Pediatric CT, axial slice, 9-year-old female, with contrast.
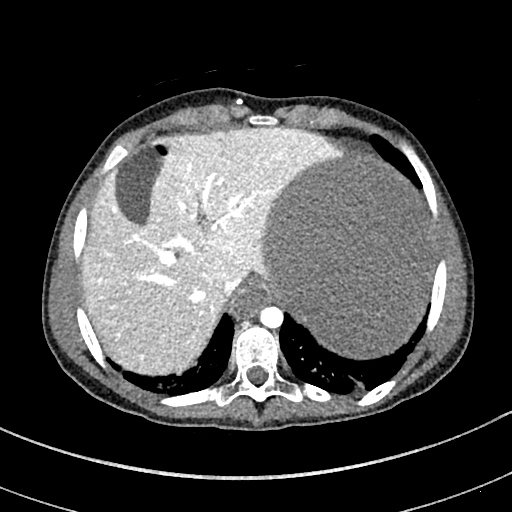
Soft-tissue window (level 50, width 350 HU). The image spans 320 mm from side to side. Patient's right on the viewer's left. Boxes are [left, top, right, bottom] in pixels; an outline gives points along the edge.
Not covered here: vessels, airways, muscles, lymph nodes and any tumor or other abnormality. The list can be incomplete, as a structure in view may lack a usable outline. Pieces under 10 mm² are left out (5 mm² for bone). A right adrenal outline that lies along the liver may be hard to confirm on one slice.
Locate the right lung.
Outline 128,372 136,374 142,378 153,378 155,381 153,385 154,387 152,389 145,389 133,383 125,376; [173, 386, 181, 393]; outline 224,316 226,316 233,325 231,347 229,349 229,356 224,369 212,383 196,391 191,388 194,386 191,385 188,380 188,389 184,392 185,382 179,381 178,379 189,371 193,374 197,374 200,371 202,367 202,355 208,347.
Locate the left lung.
Outline 286,317 306,330 315,343 330,354 354,362 369,362 392,356 399,362 399,367 390,377 371,388 366,387 363,379 351,373 343,373 341,378 344,380 347,377 352,384 351,388 344,393 337,391 335,385 333,390 328,388 338,380 332,371 330,378 317,367 308,369 308,372 318,374 323,378 326,386 324,388 309,383 292,370 280,346 280,331; outline 373,136 378,136 382,138 401,154 412,168 414,173 413,175 408,176 387,159 385,159 378,152 378,150 372,143 371,138.
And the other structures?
Liver: outline 250,128 311,132 320,135 343,154 309,164 276,196 262,225 265,271 251,271 241,278 223,282 225,303 207,342 192,362 163,374 126,369 110,357 98,339 84,283 88,229 106,177 113,172 114,200 120,213 131,224 143,227 150,219 153,186 179,138
Gallbladder: outline 145,144 152,146 160,156 162,167 151,185 147,221 145,224 140,225 130,221 117,204 115,172 118,165 136,147
Large intestine: [153, 138, 172, 157]
Esophagus: outline 251,275 257,276 267,285 271,292 272,300 256,316 247,320 240,320 236,318 232,312 230,299 238,286 248,276
Spinal canal: [249, 367, 265, 383]
Stomach: outline 350,152 373,156 400,173 421,197 435,236 432,287 419,322 398,348 369,359 348,357 327,348 277,305 263,251 264,224 283,189 305,169
Bones: outline 83,209 85,210 86,214 86,233 81,250 79,254 76,256 73,247 74,229 77,217; outline 79,309 83,311 88,319 98,341 101,350 103,365 100,364 93,356 81,334 77,318; outline 117,146 121,146 127,153 112,167 105,170 104,167 106,161; outline 253,327 268,332 276,340 277,357 274,372 299,390 302,395 300,401 293,401 279,394 268,395 259,401 247,394 240,394 221,406 215,399 208,398 199,403 184,406 171,406 162,402 166,398 203,390 214,389 219,392 230,386 239,370 235,344 242,332 with a hole 256,364 264,367 269,374 265,383 258,388 246,377 246,370; [250, 116, 276, 125]; outline 306,384 324,390 329,395 329,398 325,401 318,401 312,399 305,392; outline 392,381 394,382 394,384 390,390 380,399 367,405 359,404 359,402 373,389 386,382; outline 404,149 409,150 416,156 426,170 431,180 435,194 435,213 430,206 424,191 422,181; outline 442,262 445,266 446,274 444,298 439,317 434,326 430,329 428,322 432,306 431,298 434,278 438,266
Skin surface: outline 201,88 230,88 270,98 343,98 390,116 417,139 443,181 465,230 471,251 475,291 467,346 457,363 433,387 373,417 259,434 152,423 98,400 61,367 43,330 42,286 52,235 68,193 101,143 123,121 163,99